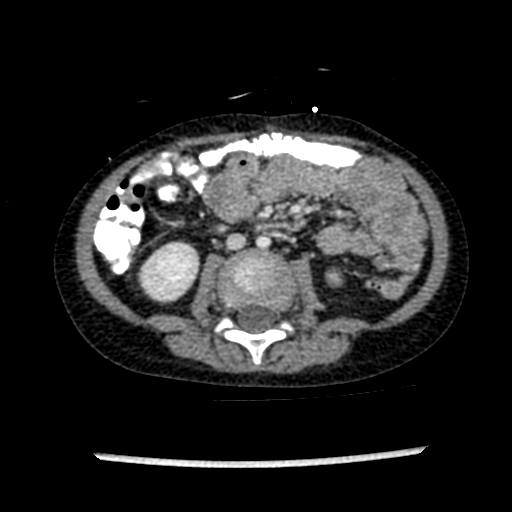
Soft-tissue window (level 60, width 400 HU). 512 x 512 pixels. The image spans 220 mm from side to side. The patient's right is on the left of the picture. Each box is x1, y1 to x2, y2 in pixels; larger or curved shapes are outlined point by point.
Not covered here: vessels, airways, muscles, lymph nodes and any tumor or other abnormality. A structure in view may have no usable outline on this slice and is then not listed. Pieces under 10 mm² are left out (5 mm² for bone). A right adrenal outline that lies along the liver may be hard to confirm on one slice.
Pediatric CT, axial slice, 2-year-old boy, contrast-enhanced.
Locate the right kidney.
Outline [170, 240, 192, 246, 198, 255, 199, 268, 194, 282, 180, 298, 169, 303, 159, 303, 152, 301, 143, 293, 138, 285, 136, 275, 142, 263, 155, 250]; about 5.4 cm² on this slice.
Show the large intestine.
Outline [268, 132, 296, 135, 308, 142, 345, 146, 356, 150, 362, 157, 352, 166, 334, 169, 288, 153, 267, 158, 234, 151, 206, 170, 211, 176, 209, 184, 190, 201, 178, 200, 173, 205, 161, 203, 151, 187, 143, 200, 145, 218, 140, 229, 141, 240, 130, 253, 131, 264, 121, 273, 112, 272, 108, 261, 94, 244, 93, 233, 108, 195, 127, 175, 161, 152, 190, 150, 195, 155]; x1=255 y1=222 x2=299 y2=231; outline [382, 252, 385, 252, 393, 257, 403, 253, 409, 259, 419, 260, 421, 262, 415, 278, 408, 284, 403, 294, 398, 299, 389, 299, 378, 291, 368, 289, 364, 286, 366, 280, 374, 275, 395, 280, 399, 275, 406, 273, 399, 268, 390, 268, 379, 271, 378, 268, 370, 262]; about 21.3 cm² on this slice.
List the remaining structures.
Small intestine: outline [237, 153, 259, 158, 263, 170, 273, 158, 283, 155, 317, 170, 327, 166, 338, 174, 342, 169, 354, 168, 372, 155, 394, 163, 407, 183, 405, 191, 418, 200, 419, 213, 427, 221, 428, 234, 421, 241, 423, 256, 412, 258, 403, 251, 393, 255, 383, 249, 367, 257, 349, 251, 323, 253, 315, 240, 318, 232, 336, 223, 349, 231, 355, 230, 360, 218, 339, 200, 317, 194, 293, 191, 282, 201, 261, 204, 247, 219, 234, 224, 222, 220, 204, 202, 202, 195, 230, 157]; about 24.3 cm² on this slice
Left kidney: x1=324 y1=267 x2=344 y2=288
Skeleton: x1=216 y1=319 x2=232 y2=331; outline [234, 329, 244, 331, 249, 334, 259, 334, 270, 329, 277, 329, 283, 331, 285, 333, 285, 336, 282, 339, 278, 339, 271, 342, 262, 351, 259, 363, 255, 363, 250, 351, 244, 345, 239, 342, 229, 340, 225, 337, 225, 332]; x1=282 y1=324 x2=291 y2=329
Outer skin contour: outline [231, 111, 262, 114, 317, 111, 346, 117, 400, 144, 436, 173, 453, 197, 463, 221, 468, 246, 468, 276, 460, 307, 447, 330, 434, 344, 403, 365, 362, 381, 320, 388, 271, 389, 224, 387, 144, 375, 113, 363, 84, 339, 64, 307, 53, 268, 56, 237, 70, 203, 103, 165, 135, 143, 184, 120]